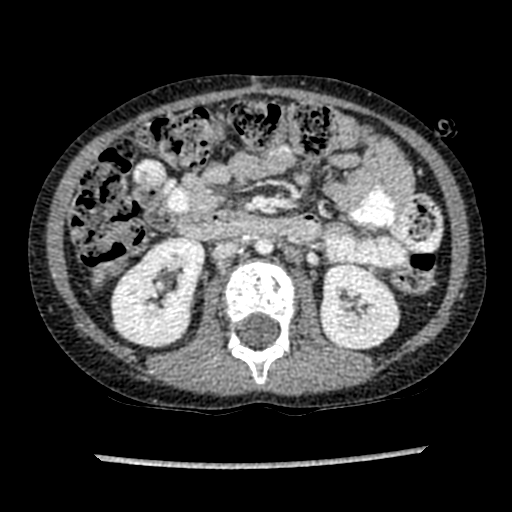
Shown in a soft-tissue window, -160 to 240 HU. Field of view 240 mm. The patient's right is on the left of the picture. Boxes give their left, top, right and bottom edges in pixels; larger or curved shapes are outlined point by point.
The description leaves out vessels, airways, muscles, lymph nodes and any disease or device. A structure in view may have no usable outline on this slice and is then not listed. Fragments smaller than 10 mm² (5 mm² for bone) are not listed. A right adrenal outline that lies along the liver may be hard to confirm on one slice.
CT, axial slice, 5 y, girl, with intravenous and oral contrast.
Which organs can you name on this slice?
Large bowel, right kidney, small bowel, duodenum and left kidney.
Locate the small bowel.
Outline (276, 149) (304, 160) (308, 165) (268, 175) (229, 195) (218, 205) (186, 218) (173, 219) (165, 205) (146, 184) (146, 174) (152, 169) (159, 169) (167, 175) (184, 174) (221, 158); outline (347, 127) (372, 130) (390, 140) (409, 162) (421, 189) (429, 233) (407, 247) (391, 266) (359, 265) (326, 257) (324, 231) (332, 205) (326, 190) (328, 175) (325, 163) (337, 151); area 36.5 cm².
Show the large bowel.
Outline (230, 103) (325, 104) (343, 115) (346, 129) (338, 147) (316, 161) (289, 146) (269, 146) (258, 150) (222, 147) (212, 160) (182, 164) (148, 151) (134, 162) (128, 188) (150, 190) (167, 214) (170, 228) (122, 272) (105, 278) (82, 279) (69, 252) (66, 217) (82, 181) (103, 149) (146, 116); outline (419, 192) (425, 192) (431, 198) (440, 214) (438, 263) (429, 288) (418, 294) (409, 294) (394, 284) (393, 277) (405, 256) (402, 213) (409, 200); area 50.2 cm².
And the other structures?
Right kidney: outline (171, 239) (196, 240) (204, 249) (191, 299) (190, 321) (181, 337) (173, 343) (153, 347) (140, 345) (115, 330) (110, 314) (110, 296) (123, 276) (145, 254); area 16.2 cm²
Duodenum: outline (217, 211) (238, 212) (260, 218) (312, 213) (319, 221) (319, 236) (314, 242) (303, 243) (261, 232) (251, 232) (226, 238) (200, 239) (188, 235) (184, 231) (185, 226) (191, 220); area 6.8 cm²
Left kidney: outline (337, 265) (353, 265) (366, 270) (385, 284) (397, 300) (399, 321) (393, 331) (374, 347) (363, 350) (343, 347) (330, 341) (322, 329) (320, 307) (323, 281) (328, 270); area 11.8 cm²
Bone: outline (255, 262) (277, 266) (290, 279) (293, 287) (293, 311) (286, 328) (288, 347) (270, 364) (262, 383) (256, 381) (245, 361) (232, 354) (229, 343) (234, 335) (240, 345) (254, 352) (262, 352) (272, 346) (280, 336) (280, 322) (262, 311) (252, 311) (241, 319) (234, 320) (228, 313) (229, 304) (226, 298) (232, 274) (241, 266)
Body surface (skin): outline (217, 74) (299, 74) (342, 80) (387, 98) (444, 137) (467, 174) (477, 201) (485, 248) (485, 289) (469, 332) (457, 349) (427, 377) (385, 399) (349, 407) (306, 409) (260, 404) (210, 411) (179, 411) (145, 405) (107, 388) (76, 365) (56, 342) (38, 310) (28, 266) (30, 221) (50, 170) (82, 132) (123, 103) (165, 84)